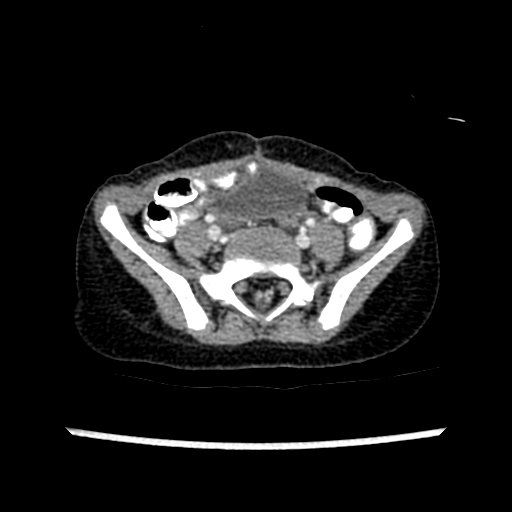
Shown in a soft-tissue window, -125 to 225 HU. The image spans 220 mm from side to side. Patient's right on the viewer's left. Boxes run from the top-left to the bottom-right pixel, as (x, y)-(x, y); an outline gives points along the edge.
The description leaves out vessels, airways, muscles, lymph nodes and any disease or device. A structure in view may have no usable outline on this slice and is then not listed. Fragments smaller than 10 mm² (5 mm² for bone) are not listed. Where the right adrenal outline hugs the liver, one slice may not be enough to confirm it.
Transverse CT slice, 2-year-old male, IV and oral contrast given.
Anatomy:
Large intestine: (142, 221)-(167, 242); outline (320, 184) (333, 184) (350, 188) (357, 192) (366, 204) (374, 222) (375, 233) (371, 245) (364, 251) (358, 253) (348, 249) (346, 244) (346, 227) (329, 218) (314, 204) (311, 191)
Small intestine: outline (252, 159) (260, 161) (259, 168) (232, 185) (219, 200) (221, 213) (227, 218) (243, 222) (240, 225) (225, 229) (215, 215) (206, 210) (168, 238) (143, 217) (144, 208) (159, 181) (186, 174) (212, 174)
Urinary bladder: outline (263, 171) (278, 173) (296, 181) (308, 191) (308, 200) (292, 214) (277, 213) (259, 218) (236, 218) (225, 214) (221, 210) (221, 202) (227, 194) (239, 184)
Skeleton: outline (109, 205) (116, 207) (129, 234) (151, 258) (180, 275) (187, 282) (195, 300) (207, 318) (207, 322) (203, 328) (194, 329) (188, 327) (183, 309) (169, 285) (144, 259) (131, 250) (102, 224) (101, 217); outline (242, 258) (258, 262) (266, 268) (277, 264) (292, 265) (308, 285) (312, 286) (317, 283) (313, 289) (312, 298) (309, 301) (305, 300) (302, 305) (292, 302) (271, 319) (266, 319) (287, 299) (293, 289) (292, 283) (287, 278) (267, 268) (255, 271) (231, 285) (235, 296) (252, 316) (247, 315) (231, 303) (226, 303) (224, 300) (210, 295) (202, 285) (200, 278) (203, 275) (219, 273) (227, 261); outline (402, 219) (405, 219) (409, 223) (413, 234) (412, 236) (388, 253) (357, 282) (343, 305) (339, 322) (333, 327) (325, 329) (319, 321) (319, 318) (339, 279) (372, 258) (388, 241)
Outer skin contour: outline (219, 131) (291, 136) (312, 142) (364, 171) (408, 188) (422, 199) (435, 227) (440, 278) (433, 308) (411, 339) (381, 357) (352, 365) (230, 372) (193, 372) (116, 361) (98, 354) (85, 343) (74, 314) (74, 264) (78, 229) (92, 195) (108, 179) (154, 160) (194, 138)